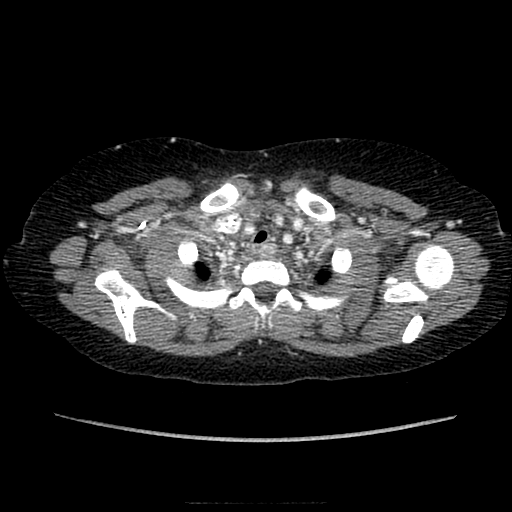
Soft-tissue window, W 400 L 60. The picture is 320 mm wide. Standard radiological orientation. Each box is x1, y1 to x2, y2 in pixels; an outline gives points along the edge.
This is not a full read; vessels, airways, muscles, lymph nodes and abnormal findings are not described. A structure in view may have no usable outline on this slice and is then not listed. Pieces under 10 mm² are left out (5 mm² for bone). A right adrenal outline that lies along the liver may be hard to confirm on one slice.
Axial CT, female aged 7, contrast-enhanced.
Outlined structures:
Right lung: x1=198 y1=266 x2=206 y2=275. The spinal canal is at x1=253 y1=283 x2=277 y2=298. Esophagus: x1=257 y1=243 x2=276 y2=259. The skeleton is at outline [113, 269, 117, 270, 121, 278, 144, 299, 157, 304, 163, 310, 147, 305, 139, 305, 135, 307, 133, 311, 133, 329, 136, 339, 133, 342, 126, 339, 124, 328, 115, 314, 112, 300, 105, 292, 98, 289, 95, 285, 96, 278, 100, 274]; outline [169, 279, 172, 279, 180, 285, 194, 291, 201, 292, 227, 289, 231, 291, 232, 298, 236, 297, 241, 289, 246, 287, 249, 288, 253, 293, 254, 301, 259, 306, 265, 306, 268, 311, 262, 315, 245, 298, 243, 299, 241, 305, 234, 309, 230, 307, 229, 298, 224, 303, 215, 307, 192, 306, 183, 301, 174, 293, 168, 284]; x1=178 y1=242 x2=197 y2=263; x1=201 y1=183 x2=238 y2=213; x1=242 y1=260 x2=289 y2=285; outline [282, 289, 286, 289, 291, 294, 291, 296, 301, 304, 298, 310, 296, 311, 289, 304, 289, 301, 287, 299, 279, 301, 274, 306, 276, 302, 276, 295]; outline [302, 188, 304, 188, 311, 194, 317, 195, 327, 201, 333, 208, 335, 216, 334, 218, 322, 222, 316, 221, 315, 218, 308, 215, 298, 205, 296, 201, 296, 195]; outline [300, 287, 303, 287, 308, 294, 315, 298, 329, 298, 336, 304, 319, 310, 314, 309, 306, 303, 302, 296, 298, 295, 297, 290]; x1=332 y1=250 x2=351 y2=272; x1=384 y1=281 x2=427 y2=302; x1=386 y1=277 x2=396 y2=284; outline [416, 315, 419, 315, 423, 321, 421, 329, 415, 338, 410, 342, 405, 342, 402, 340, 402, 336, 408, 324]; x1=416 y1=246 x2=453 y2=288. Outer skin contour: outline [163, 136, 187, 138, 231, 150, 257, 150, 319, 138, 362, 138, 400, 144, 427, 154, 461, 182, 483, 194, 510, 233, 510, 297, 503, 314, 473, 342, 434, 363, 376, 377, 218, 386, 128, 375, 99, 365, 23, 309, 1, 274, 1, 254, 20, 235, 42, 193, 80, 160, 110, 146].